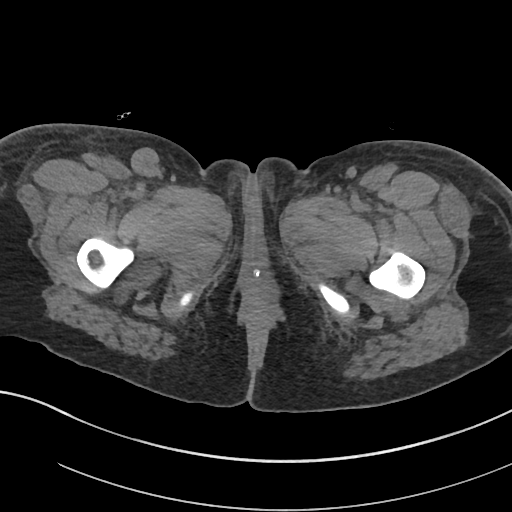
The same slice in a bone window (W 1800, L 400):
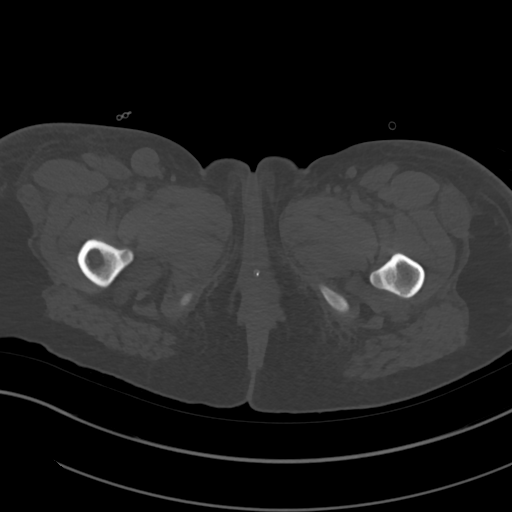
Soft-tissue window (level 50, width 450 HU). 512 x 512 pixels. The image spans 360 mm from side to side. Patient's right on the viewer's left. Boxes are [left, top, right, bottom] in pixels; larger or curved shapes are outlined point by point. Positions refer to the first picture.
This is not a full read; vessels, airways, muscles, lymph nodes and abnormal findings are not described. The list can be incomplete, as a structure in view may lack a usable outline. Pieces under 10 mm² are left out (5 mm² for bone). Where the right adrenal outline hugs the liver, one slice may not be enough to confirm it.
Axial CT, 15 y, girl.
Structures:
The right proximal femur is at [76, 238, 133, 289]. Left proximal femur: [369, 251, 425, 299]. Other bones at [181, 294, 190, 304]; outline 321,286 325,286 340,295 348,305 347,310 341,312 330,305 320,289. Skin surface at outline 55,122 121,126 148,132 174,142 207,165 219,160 236,160 254,166 267,158 282,158 302,167 352,146 378,140 417,140 456,150 478,162 511,189 511,350 458,379 395,403 362,409 289,413 263,411 249,405 218,407 181,401 65,359 33,341 1,336 0,139 29,126.